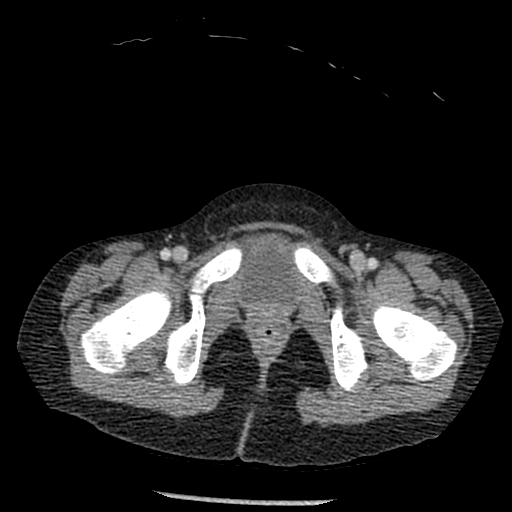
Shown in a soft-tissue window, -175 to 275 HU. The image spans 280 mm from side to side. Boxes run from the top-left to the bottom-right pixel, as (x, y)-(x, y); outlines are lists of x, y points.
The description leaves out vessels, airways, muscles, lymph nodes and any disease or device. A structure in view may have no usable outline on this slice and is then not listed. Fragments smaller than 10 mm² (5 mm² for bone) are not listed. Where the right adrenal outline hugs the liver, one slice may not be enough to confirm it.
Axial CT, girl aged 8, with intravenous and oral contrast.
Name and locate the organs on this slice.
The bladder is at outline (265, 240) (284, 244) (293, 256) (297, 271) (297, 288) (294, 296) (287, 301) (260, 303) (250, 302) (245, 297) (241, 274) (247, 251) (254, 244). The upper right femur is at outline (153, 291) (163, 292) (170, 299) (169, 311) (160, 327) (127, 350) (126, 368) (122, 373) (106, 374) (94, 368) (82, 351) (82, 333) (114, 310) (142, 294). Upper left femur at outline (382, 308) (399, 309) (418, 316) (450, 336) (456, 346) (453, 359) (447, 367) (435, 377) (415, 378) (411, 365) (382, 339) (376, 328) (375, 315). Remaining bones at outline (233, 248) (240, 253) (239, 265) (235, 272) (223, 280) (212, 282) (198, 294) (201, 298) (205, 318) (198, 367) (188, 382) (180, 384) (175, 380) (174, 373) (166, 367) (168, 339) (171, 333) (186, 324) (192, 317) (193, 309) (190, 296) (196, 293) (192, 290) (196, 275) (216, 256); (295, 248)-(331, 282); outline (336, 310) (340, 310) (343, 324) (360, 338) (359, 341) (363, 350) (363, 357) (367, 366) (359, 374) (360, 377) (357, 378) (349, 389) (344, 388) (338, 382) (333, 371) (334, 360) (330, 324). Body surface (skin): outline (259, 183) (287, 184) (309, 190) (331, 203) (358, 227) (450, 254) (466, 263) (482, 279) (499, 310) (497, 338) (471, 393) (436, 435) (415, 445) (336, 465) (277, 467) (244, 461) (205, 461) (127, 443) (57, 410) (43, 397) (24, 363) (18, 336) (34, 292) (64, 255) (104, 238) (171, 226) (224, 192).